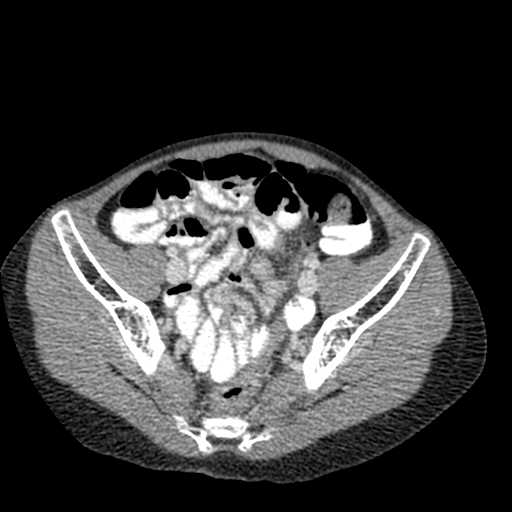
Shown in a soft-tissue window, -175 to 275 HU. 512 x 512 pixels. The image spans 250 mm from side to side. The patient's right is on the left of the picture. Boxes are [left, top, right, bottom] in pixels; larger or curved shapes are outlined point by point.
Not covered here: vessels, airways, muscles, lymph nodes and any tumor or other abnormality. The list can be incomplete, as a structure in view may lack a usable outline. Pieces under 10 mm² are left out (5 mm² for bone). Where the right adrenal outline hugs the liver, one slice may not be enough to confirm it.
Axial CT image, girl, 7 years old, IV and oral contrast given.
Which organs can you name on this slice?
Small intestine, large intestine and rectum.
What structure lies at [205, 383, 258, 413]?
Rectum.
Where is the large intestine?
Outline 234,154 256,154 306,172 329,174 355,191 367,210 361,219 327,221 323,226 309,261 285,305 283,320 289,334 281,359 273,372 255,385 241,384 237,373 240,368 253,364 264,348 270,329 274,284 308,212 307,203 274,170 252,184 241,176 191,179 182,198 164,197 158,188 151,203 127,206 122,202 124,191 131,184 166,164; 25.2 cm².
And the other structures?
Small intestine: outline 269,176 278,177 296,198 298,205 293,224 266,295 259,346 239,361 231,379 213,380 196,369 177,341 176,327 163,302 167,280 164,249 155,244 120,241 114,233 111,219 118,210 140,210 155,205 160,199 186,198 193,192 195,183 240,181 255,185; outline 363,221 367,221 370,225 368,244 353,253 331,254 319,261 313,286 313,316 302,327 293,328 287,319 287,310 300,281 313,259 324,231 328,226 349,225; 57.9 cm²
Bones: outline 62,210 68,211 81,238 104,271 125,292 149,308 163,346 150,373 144,371 143,363 121,339 109,311 87,290 68,264 51,221 52,217; outline 226,417 237,417 240,419 245,417 247,418 248,422 245,429 252,436 257,431 262,432 266,429 270,430 270,436 266,439 255,441 249,448 243,451 238,447 243,441 241,436 237,435 234,437 223,437 216,436 211,433 205,437 211,446 211,451 208,452 200,450 196,439 190,434 185,433 178,426 178,418 183,418 189,426 199,430 205,425 203,422 204,418 225,419; outline 415,233 424,236 430,244 400,298 358,336 316,389 308,389 304,366 312,350 313,339 323,323 331,315 352,306 371,291 398,261
Skin surface: outline 230,132 263,132 300,138 320,145 351,163 436,234 469,283 483,318 486,334 483,367 474,383 455,403 391,450 354,467 308,481 278,484 224,480 148,469 94,451 71,433 41,394 18,349 1,300 1,259 49,206 156,150 201,136